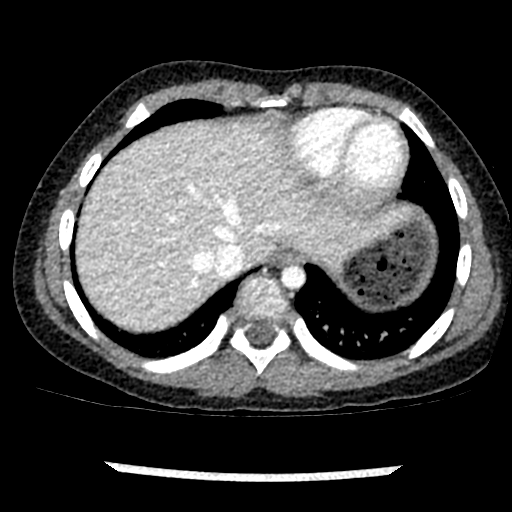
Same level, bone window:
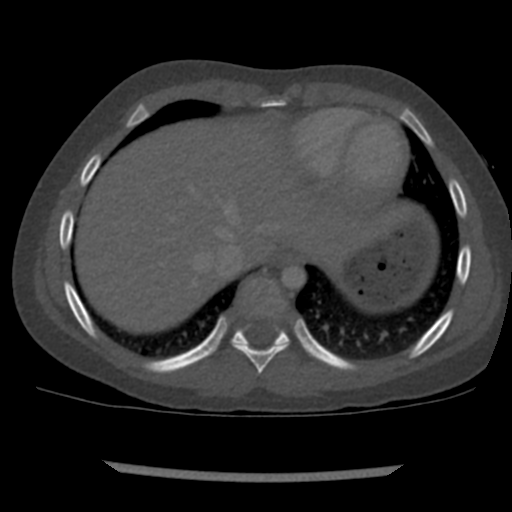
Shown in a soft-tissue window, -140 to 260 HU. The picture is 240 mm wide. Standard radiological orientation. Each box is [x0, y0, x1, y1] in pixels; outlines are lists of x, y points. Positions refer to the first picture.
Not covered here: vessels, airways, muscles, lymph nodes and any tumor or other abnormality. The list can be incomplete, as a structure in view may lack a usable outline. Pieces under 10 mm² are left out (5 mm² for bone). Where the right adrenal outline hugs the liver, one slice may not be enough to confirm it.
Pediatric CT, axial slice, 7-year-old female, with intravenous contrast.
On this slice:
[{"structure": "spinal canal", "location": ["[250, 324, 272, 344]"]},
{"structure": "right lung", "location": ["outline 234,281 237,282 237,288 233,300 229,307 218,316 208,334 195,345 173,354 141,355 106,334 93,315 93,313 101,317 119,331 133,335 156,334 182,323 215,293", "outline 184,99 196,99 212,102 221,107 221,113 213,117 187,119 163,125 117,149 121,141 136,126 161,107 171,102"]},
{"structure": "left lung", "location": ["outline 308,266 314,266 321,272 333,289 333,300 335,302 335,306 334,308 332,308 333,312 329,315 329,317 331,318 329,320 324,319 321,322 318,322 322,312 322,310 318,307 312,309 310,308 309,311 312,313 307,316 304,313 301,313 296,307 296,298 308,281", "outline 407,131 412,132 427,151 447,189 457,221 457,256 451,288 439,313 424,321 420,321 411,310 434,282 440,265 442,241 438,224 426,206 405,195 404,182 410,163 415,157 412,154"]},
{"structure": "heart", "location": ["outline 335,106 381,113 401,128 407,142 408,161 398,193 385,205 363,215 334,209 313,198 289,175 280,157 278,131 289,114"]},
{"structure": "esophagus", "location": ["[270, 251, 296, 266]"]},
{"structure": "liver", "location": ["outline 268,111 282,113 275,138 281,166 315,202 355,217 368,216 402,201 415,205 421,212 395,221 357,245 332,270 327,270 297,249 278,249 264,261 223,284 178,323 159,331 128,331 100,314 80,281 75,238 84,199 102,167 122,148 160,128 191,120"]},
{"structure": "stomach", "location": ["outline 416,214 424,214 431,219 437,237 437,258 426,287 412,302 402,307 380,312 360,308 334,282 334,272 356,248"]},
{"structure": "skeleton", "location": ["[59, 210, 73, 248]", "outline 66,282 68,282 73,287 87,312 95,330 96,334 94,336 90,335 82,327 70,308 64,290 64,284", "[80, 154, 100, 185]", "[127, 104, 148, 126]", "outline 221,317 225,318 227,327 217,347 209,355 190,365 171,372 160,373 151,371 145,367 145,364 148,362 170,358 194,348 211,333", "outline 239,329 243,331 243,334 249,345 257,350 263,350 268,348 274,342 281,331 283,331 287,335 289,343 284,349 278,352 261,371 258,371 250,359 245,354 234,347 231,342 234,334", "[262, 100, 284, 106]", "[266, 296, 281, 304]", "[269, 284, 277, 293]", "outline 299,319 302,320 311,336 321,346 352,364 353,368 339,369 324,363 308,353 302,346 294,331 294,325 296,321", "[400, 109, 432, 145]", "outline 449,310 452,312 452,317 448,326 440,337 422,353 416,356 412,356 410,352 420,338 444,313", "[449, 179, 467, 216]", "[456, 246, 471, 283]"]},
{"structure": "outer skin contour", "location": ["outline 183,60 224,62 270,70 328,65 376,68 409,81 451,118 484,161 510,211 510,301 489,357 476,374 455,387 432,395 371,406 302,412 206,411 167,407 131,397 67,366 36,341 20,316 13,290 16,243 34,190 69,136 115,87 151,66"]}]